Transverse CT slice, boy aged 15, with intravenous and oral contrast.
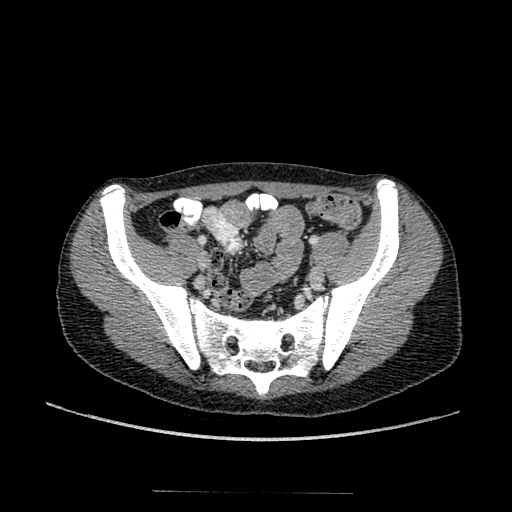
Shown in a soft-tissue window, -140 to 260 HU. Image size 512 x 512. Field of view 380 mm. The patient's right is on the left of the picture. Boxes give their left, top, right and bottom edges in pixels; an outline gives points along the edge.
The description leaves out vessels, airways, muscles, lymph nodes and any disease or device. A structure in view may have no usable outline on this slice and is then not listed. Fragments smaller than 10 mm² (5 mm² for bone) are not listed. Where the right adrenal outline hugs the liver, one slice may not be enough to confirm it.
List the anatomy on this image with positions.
- Small bowel: outline (252, 193) (267, 194) (281, 206) (295, 204) (299, 207) (304, 219) (300, 237) (303, 255) (285, 283) (272, 285) (245, 310) (235, 312) (219, 302) (206, 280) (210, 249) (217, 242) (216, 238) (204, 228) (188, 233) (168, 232) (156, 221) (177, 197) (200, 201) (205, 207) (219, 206) (228, 199) (244, 200)
- Large bowel: outline (326, 193) (344, 194) (354, 198) (358, 202) (362, 213) (362, 221) (358, 227) (344, 227) (331, 221) (314, 218) (308, 214) (304, 204)
- Bone: outline (111, 185) (123, 189) (124, 230) (135, 263) (153, 282) (183, 288) (188, 307) (191, 298) (215, 313) (238, 320) (280, 322) (303, 311) (319, 297) (327, 296) (316, 359) (309, 360) (311, 365) (307, 366) (307, 373) (304, 376) (278, 376) (261, 394) (246, 375) (217, 373) (199, 345) (195, 314) (190, 311) (199, 355) (199, 365) (192, 369) (170, 341) (147, 296) (113, 262) (100, 202) (105, 195) (103, 191) with a hole (284, 333) (293, 340) (294, 349) (290, 353) (279, 346) with a hole (228, 335) (235, 335) (239, 340) (239, 348) (228, 355) (223, 353) with a hole (248, 359) (259, 364) (271, 360) (276, 367) (267, 373) (253, 372) (244, 367) (243, 363); outline (383, 179) (393, 182) (397, 192) (396, 258) (388, 271) (370, 290) (348, 341) (333, 365) (326, 369) (322, 357) (331, 292) (364, 275) (372, 264) (381, 229) (377, 185)
- Body surface (skin): outline (227, 162) (277, 162) (348, 174) (386, 174) (411, 188) (441, 222) (455, 255) (462, 321) (461, 347) (455, 360) (437, 375) (392, 397) (361, 409) (324, 417) (192, 411) (116, 383) (89, 367) (64, 336) (56, 298) (62, 244) (80, 208) (100, 185) (115, 178) (149, 178) (195, 166)